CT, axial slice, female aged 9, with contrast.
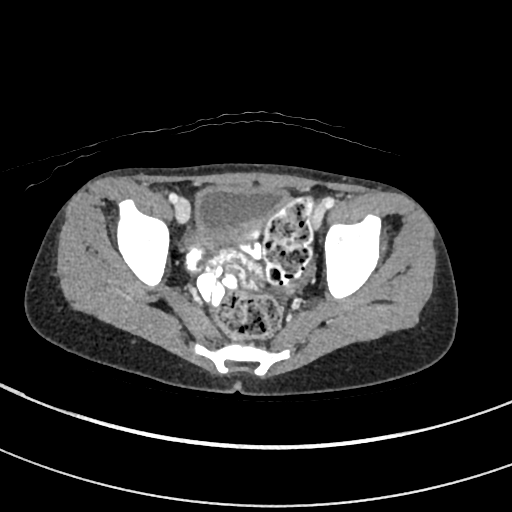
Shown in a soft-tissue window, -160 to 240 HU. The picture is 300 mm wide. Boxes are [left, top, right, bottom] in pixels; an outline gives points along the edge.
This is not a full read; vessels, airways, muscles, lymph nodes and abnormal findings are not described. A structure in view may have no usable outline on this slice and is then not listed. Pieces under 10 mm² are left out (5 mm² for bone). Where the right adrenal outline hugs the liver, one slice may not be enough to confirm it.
Anatomy:
[{"structure": "gonads (ovaries)", "location": ["[182, 228, 194, 249]", "[304, 264, 316, 279]"]},
{"structure": "small intestine", "location": ["outline 258,227 261,228 260,254 265,290 258,293 244,287 233,287 223,295 215,307 210,306 198,291 196,276 186,269 186,252 198,241 208,247 233,244"]},
{"structure": "urinary bladder", "location": ["outline 210,186 282,188 288,192 289,197 270,215 249,229 232,236 212,236 198,227 194,214 196,193"]},
{"structure": "rectum", "location": ["outline 236,288 269,296 279,303 283,312 282,322 274,334 266,339 255,341 232,340 224,335 216,323 216,309 226,294"]},
{"structure": "large intestine", "location": ["outline 302,195 313,197 313,212 310,221 314,234 313,256 292,282 283,287 271,285 265,279 265,264 262,256 265,225 287,203"]},
{"structure": "bones", "location": ["outline 127,199 130,199 141,213 163,222 168,231 169,241 163,273 160,280 153,286 142,281 134,273 118,247 119,204", "outline 197,344 211,352 220,350 226,346 237,344 242,347 251,346 271,354 288,350 289,356 285,359 275,361 262,375 258,375 254,371 260,363 258,361 250,360 247,361 226,359 223,364 227,368 227,371 220,372 211,359 204,355 196,353 195,347", "outline 369,214 380,220 378,258 375,267 355,291 342,298 336,298 331,294 327,282 326,236 333,225 359,223"]},
{"structure": "skin surface", "location": ["outline 231,162 292,165 366,178 391,185 418,202 434,222 445,244 457,292 457,328 444,355 417,374 373,387 315,395 252,397 206,393 157,383 77,357 51,344 35,331 27,317 24,302 30,270 53,218 81,186 99,174 119,168 176,168"]}]